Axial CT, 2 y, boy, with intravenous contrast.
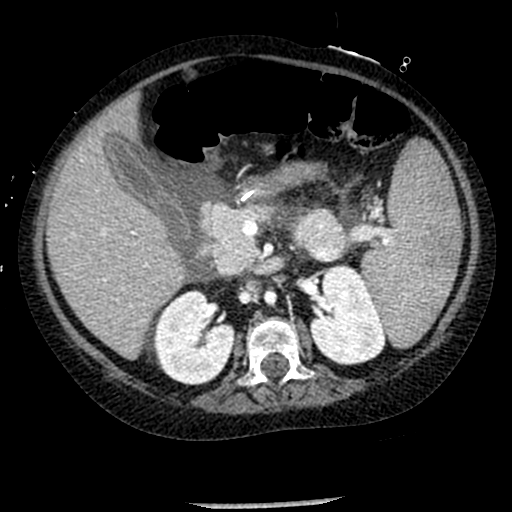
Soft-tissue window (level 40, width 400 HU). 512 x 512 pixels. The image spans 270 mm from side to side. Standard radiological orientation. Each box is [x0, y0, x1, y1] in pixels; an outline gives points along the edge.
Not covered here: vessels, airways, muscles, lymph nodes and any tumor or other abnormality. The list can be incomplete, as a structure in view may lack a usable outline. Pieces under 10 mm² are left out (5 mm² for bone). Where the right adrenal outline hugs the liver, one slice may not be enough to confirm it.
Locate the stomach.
Outline 296,159 325,161 328,165 328,179 285,189 272,203 256,201 241,206 237,205 233,189 247,176 267,174 281,164.
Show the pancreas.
Outline 218,202 223,202 232,209 240,209 255,203 268,204 277,208 275,217 267,225 251,218 245,218 241,221 240,230 244,235 253,238 257,247 257,254 247,269 227,277 219,275 212,254 211,209; [292, 208, 347, 251].
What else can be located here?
- Liver: outline 135,90 140,91 136,118 140,140 138,142 106,127 100,133 103,156 117,188 161,223 168,246 183,266 184,279 178,291 152,317 139,355 131,360 90,331 68,303 48,259 47,222 54,188 69,154 105,112
- Gallbladder: outline 109,135 119,139 147,170 160,188 176,202 187,221 189,229 189,237 187,239 179,239 170,233 165,228 156,209 118,179 106,147 106,138
- Large intestine: outline 264,62 332,72 368,84 403,104 410,113 409,124 393,142 374,148 355,147 348,142 346,135 338,141 320,137 307,127 291,134 254,131 231,134 222,137 213,147 204,147 205,157 198,162 176,159 157,146 154,135 158,124 151,112 164,89 177,84 186,86 231,66
- Right kidney: outline 189,291 202,293 207,307 191,326 186,345 188,350 199,353 208,343 208,333 215,325 229,324 233,329 233,342 225,365 215,377 197,384 182,383 168,375 158,362 154,346 156,325 163,308
- Duodenum: [198, 201, 211, 237]
- Small intestine: [251, 255, 285, 276]; [274, 141, 306, 158]
- Spinal canal: [260, 354, 288, 376]
- Left kidney: outline 332,266 347,266 355,270 375,307 383,329 384,343 381,351 370,359 339,363 325,355 311,335 310,321 314,317 333,325 339,323 338,303 329,302 322,291 323,276
- Spleen: outline 414,137 432,144 449,172 459,208 462,242 455,278 439,313 418,340 408,347 398,348 388,337 360,263 366,251 382,247 392,235 387,209 392,174 402,150
- Bones: outline 271,320 287,324 294,333 299,361 295,369 299,374 308,376 307,377 290,378 283,381 290,369 289,360 280,351 274,351 267,353 259,363 260,371 265,376 266,380 254,384 250,383 255,373 252,368 250,369 249,338 256,327
- Skin surface: outline 233,34 274,36 309,46 338,47 376,61 400,76 437,109 463,140 481,174 491,204 496,237 495,271 487,307 471,342 446,379 424,400 398,415 362,425 286,430 220,441 160,437 124,423 93,401 59,362 30,313 17,263 20,217 34,173 57,136 96,92 140,60 179,43